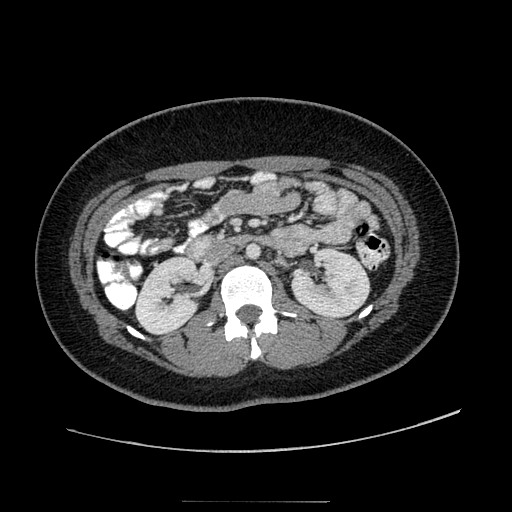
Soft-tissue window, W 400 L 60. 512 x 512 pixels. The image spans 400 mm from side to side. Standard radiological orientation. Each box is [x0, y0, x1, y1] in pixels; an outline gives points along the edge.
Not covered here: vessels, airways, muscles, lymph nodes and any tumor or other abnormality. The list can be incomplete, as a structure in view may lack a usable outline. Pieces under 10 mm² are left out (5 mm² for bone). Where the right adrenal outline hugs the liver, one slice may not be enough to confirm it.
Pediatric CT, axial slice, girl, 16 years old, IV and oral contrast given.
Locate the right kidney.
Outline 173,257 184,257 195,265 197,271 195,279 188,282 180,281 173,292 197,302 197,307 194,313 179,327 165,333 155,334 146,330 138,321 135,312 136,302 144,282 153,269.
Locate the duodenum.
Outline 243,234 268,235 272,236 275,242 273,245 269,246 257,241 226,243 215,247 203,259 199,261 193,260 185,253 186,246 193,239 201,235 210,235 219,239 224,239.
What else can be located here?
- Spinal canal: [238, 305, 260, 321]
- Small intestine: outline 260,171 302,180 325,181 336,190 346,188 369,203 377,217 378,229 374,230 368,220 360,220 353,226 349,239 342,244 315,241 299,253 283,255 275,247 277,238 270,233 272,230 297,222 318,228 335,218 315,212 311,208 314,194 299,185 290,189 300,195 300,203 293,209 270,214 231,215 191,238 181,253 166,249 150,255 133,256 113,248 104,239 106,223 143,196 212,176 253,176
- Large intestine: [97, 248, 143, 309]; [355, 222, 389, 270]
- Left kidney: outline 321,249 333,249 348,254 360,263 367,275 369,281 367,296 357,309 347,315 341,317 320,315 302,304 292,290 292,280 297,273 302,271 315,273 318,270 318,262 314,254
- Skeleton: [127, 326, 143, 338]; outline 241,266 256,268 269,281 277,331 274,334 262,332 258,336 254,328 260,321 263,311 258,305 246,303 234,313 240,323 246,327 247,334 245,337 235,337 228,341 224,330 228,316 222,299 221,285 227,273; [250, 338, 261, 358]; [283, 312, 295, 316]; [359, 306, 371, 317]
- Outer skin contour: outline 244,96 289,98 339,108 377,124 409,147 439,184 453,217 459,246 459,269 453,299 436,332 411,359 385,375 334,395 213,413 151,405 89,375 67,355 54,337 36,287 34,259 40,223 52,194 68,169 109,133 167,108